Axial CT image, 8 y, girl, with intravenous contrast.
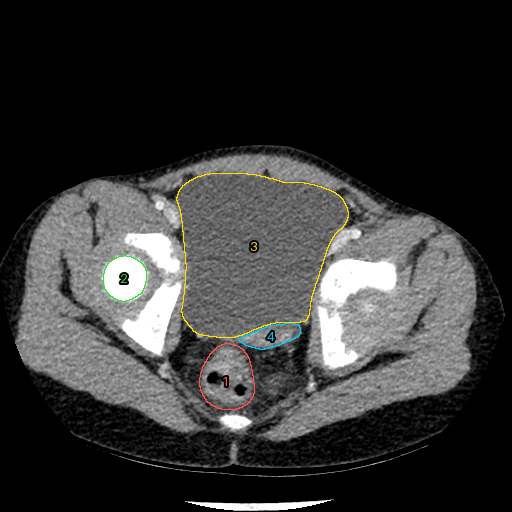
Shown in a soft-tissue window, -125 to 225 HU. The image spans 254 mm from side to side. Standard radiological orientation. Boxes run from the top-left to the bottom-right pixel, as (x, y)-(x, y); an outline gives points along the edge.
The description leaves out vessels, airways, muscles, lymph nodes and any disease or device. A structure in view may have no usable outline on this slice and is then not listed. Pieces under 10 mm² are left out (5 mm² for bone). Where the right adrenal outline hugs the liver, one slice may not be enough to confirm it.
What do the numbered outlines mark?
1: rectum
2: right femoral head
3: urinary bladder
4: uterus and cervix
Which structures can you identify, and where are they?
[{"structure": "urinary bladder", "location": ["outline (209, 173) (247, 173) (283, 182) (304, 182) (329, 189) (343, 199) (348, 217) (327, 248) (305, 321) (276, 322) (235, 337) (216, 337) (196, 333) (184, 320) (181, 308) (186, 264) (176, 197) (186, 182)"], "area": "54.0 cm²"},
{"structure": "rectum", "location": ["outline (224, 343) (235, 344) (244, 350) (249, 358) (253, 375) (253, 396) (247, 404) (236, 409) (221, 409) (211, 405) (202, 395) (199, 386) (200, 372) (204, 362) (217, 346)"], "area": "7.3 cm²"},
{"structure": "uterus and cervix", "location": ["(239, 323)-(300, 349)"], "area": "2.7 cm²"},
{"structure": "right femoral head", "location": ["(102, 255)-(146, 301)"], "area": "4.0 cm²"},
{"structure": "left femoral head", "location": ["(359, 301)-(377, 316)"]},
{"structure": "other bones", "location": ["outline (163, 283) (166, 283) (169, 287) (179, 283) (180, 288) (167, 323) (161, 350) (159, 353) (155, 353) (129, 336) (123, 329) (122, 324) (127, 319) (135, 321) (156, 290)", "outline (131, 233) (160, 233) (165, 236) (169, 240) (169, 246) (172, 250) (169, 255) (171, 258) (175, 258) (179, 262) (179, 268) (174, 272) (166, 272) (164, 268) (159, 267) (157, 263) (144, 249) (136, 247) (131, 243) (127, 243) (125, 241) (127, 235)", "(222, 415)-(249, 428)", "outline (319, 307) (325, 308) (327, 316) (329, 318) (332, 316) (334, 311) (337, 313) (341, 320) (340, 324) (342, 331) (340, 335) (340, 340) (344, 344) (344, 351) (348, 353) (352, 350) (357, 354) (357, 357) (353, 361) (336, 367) (331, 367) (324, 362) (325, 361) (321, 340) (320, 317) (318, 310)", "(320, 259)-(396, 306)"]},
{"structure": "skin surface", "location": ["outline (255, 144) (292, 147) (322, 158) (382, 194) (440, 220) (476, 249) (499, 293) (502, 316) (495, 343) (475, 385) (452, 418) (427, 439) (380, 457) (330, 467) (184, 467) (132, 457) (82, 439) (51, 408) (20, 354) (1, 300) (1, 254) (25, 219) (40, 204) (76, 184) (97, 177) (155, 168) (207, 150)"]}]